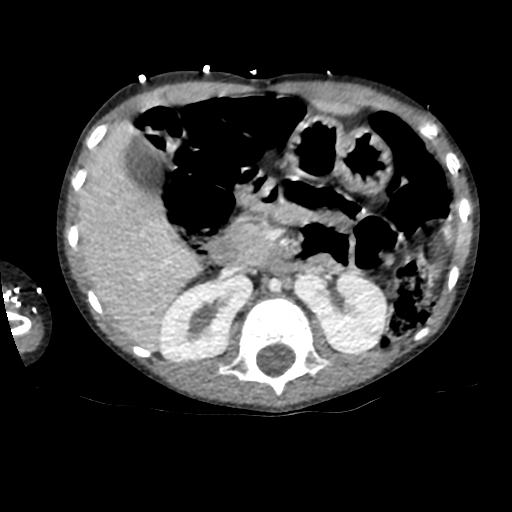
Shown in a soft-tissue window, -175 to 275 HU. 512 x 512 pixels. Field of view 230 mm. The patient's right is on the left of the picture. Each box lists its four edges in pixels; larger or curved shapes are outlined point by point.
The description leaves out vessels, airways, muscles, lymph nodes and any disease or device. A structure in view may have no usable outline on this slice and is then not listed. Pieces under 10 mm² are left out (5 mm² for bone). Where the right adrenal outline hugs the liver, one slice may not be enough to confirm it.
Transverse CT slice, male, 5 years old, with intravenous contrast.
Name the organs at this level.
Liver, gallbladder, small intestine, large intestine, right and left kidneys, duodenum, pancreas, spinal canal, stomach and spleen.
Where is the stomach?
Outline (319, 115) (337, 120) (345, 132) (356, 127) (366, 128) (385, 143) (392, 158) (392, 173) (380, 191) (374, 194) (355, 193) (333, 177) (311, 179) (292, 170) (287, 160) (289, 146) (298, 130) (308, 120).
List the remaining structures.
- Liver: outline (124, 119) (131, 128) (119, 150) (126, 178) (141, 192) (157, 196) (167, 226) (201, 264) (199, 272) (165, 308) (159, 325) (158, 346) (153, 350) (131, 339) (109, 314) (90, 275) (82, 242) (80, 208) (88, 172) (101, 146); left=312, top=100, right=357, bottom=114
- Gallbladder: left=121, top=134, right=160, bottom=192
- Small intestine: left=131, top=103, right=182, bottom=163; outline (253, 166) (260, 166) (277, 178) (290, 176) (335, 186) (367, 210) (384, 217) (400, 239) (393, 262) (362, 274) (329, 270) (324, 265) (327, 249) (317, 238) (240, 205) (238, 184) (245, 170)
- Large intestine: outline (240, 94) (295, 98) (306, 105) (307, 113) (283, 145) (262, 162) (243, 170) (236, 186) (232, 215) (207, 246) (215, 269) (202, 273) (202, 262) (168, 225) (160, 204) (160, 191) (174, 150) (185, 136) (180, 108) (196, 99); outline (377, 110) (397, 114) (414, 129) (443, 168) (452, 200) (448, 219) (439, 225) (424, 247) (433, 283) (431, 294) (436, 302) (435, 309) (419, 327) (384, 349) (379, 344) (390, 308) (392, 271) (409, 254) (386, 213) (385, 191) (395, 166) (390, 147) (369, 120)
- Right and left kidneys: outline (235, 275) (248, 278) (252, 292) (233, 315) (225, 349) (217, 355) (201, 359) (167, 359) (160, 349) (160, 331) (170, 304) (194, 286); outline (344, 274) (357, 276) (374, 284) (381, 291) (386, 305) (379, 339) (372, 347) (359, 353) (345, 353) (336, 349) (326, 337) (316, 315) (294, 290) (295, 280) (299, 276) (319, 276) (327, 285) (332, 305) (343, 313) (344, 300) (336, 288) (336, 281)
- Duodenum: left=209, top=234, right=244, bottom=266; left=263, top=235, right=325, bottom=274
- Pancreas: left=229, top=217, right=272, bottom=264
- Spinal canal: left=256, top=345, right=293, bottom=376
- Spleen: left=431, top=234, right=447, bottom=279
- Skeleton: left=8, top=311, right=31, bottom=335; left=68, top=226, right=78, bottom=248; left=72, top=170, right=86, bottom=190; left=87, top=125, right=106, bottom=148; left=88, top=291, right=101, bottom=313; left=133, top=346, right=149, bottom=356; outline (271, 299) (289, 302) (303, 313) (311, 332) (313, 349) (320, 358) (327, 361) (313, 374) (308, 371) (288, 380) (279, 394) (268, 383) (241, 380) (233, 373) (219, 372) (221, 366) (227, 366) (238, 357) (242, 328) (250, 311) (257, 304) with a hole (276, 341) (289, 345) (296, 357) (287, 371) (281, 376) (271, 378) (260, 371) (255, 357) (259, 349); left=415, top=328, right=427, bottom=339; left=420, top=123, right=436, bottom=138; left=446, top=153, right=459, bottom=173; left=448, top=267, right=458, bottom=288; left=458, top=199, right=470, bottom=223
- Outer skin contour: outline (1, 264) (12, 266) (25, 273) (36, 283) (47, 300) (51, 315) (50, 334) (45, 347) (34, 356) (24, 354) (19, 348) (1, 305) (3, 301); outline (184, 70) (202, 70) (205, 73) (213, 70) (252, 79) (297, 73) (362, 76) (406, 94) (443, 124) (463, 154) (473, 177) (479, 206) (479, 233) (473, 272) (463, 299) (443, 331) (426, 348) (398, 368) (357, 390) (295, 413) (271, 415) (213, 405) (182, 395) (135, 368) (95, 333) (68, 291) (58, 258) (57, 209) (68, 163) (84, 128) (114, 94) (137, 80) (142, 83) (148, 76)